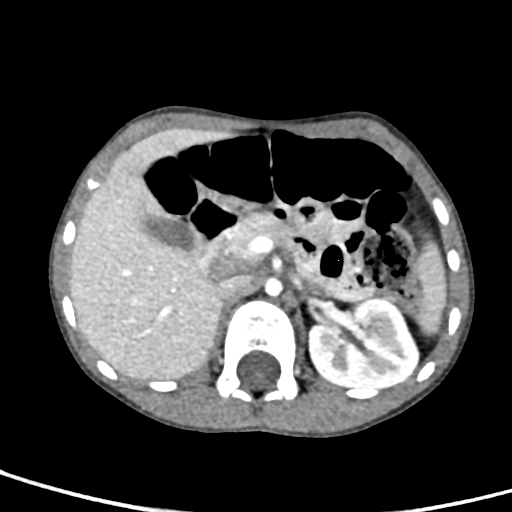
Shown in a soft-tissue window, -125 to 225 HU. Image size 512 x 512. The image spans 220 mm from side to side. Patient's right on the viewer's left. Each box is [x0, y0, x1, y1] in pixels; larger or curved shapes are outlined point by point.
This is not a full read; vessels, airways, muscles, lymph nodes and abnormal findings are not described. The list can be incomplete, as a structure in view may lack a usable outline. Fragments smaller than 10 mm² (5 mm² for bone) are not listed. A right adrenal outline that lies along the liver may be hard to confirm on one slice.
Transverse CT slice, 5 y, boy, contrast given.
Structures:
Spinal canal: outline 254,352 265,353 273,358 277,363 277,377 274,383 268,387 255,389 250,388 242,381 240,377 239,367 242,360 246,356. Liver: outline 177,128 223,131 231,135 186,143 153,156 139,177 145,193 161,212 143,210 136,218 136,227 158,246 190,257 212,284 222,303 209,352 197,369 174,379 133,377 101,357 79,327 71,290 72,253 87,203 105,183 116,160 144,138. Gallbladder at outline 144,212 167,216 190,227 197,240 197,250 193,253 184,253 161,245 147,237 138,227 138,218. Spleen: outline 431,237 435,240 443,260 447,287 447,303 442,314 439,329 435,333 424,335 418,327 423,291 418,274 417,262 425,242. The stomach is at [228, 201, 252, 212]. Pancreas at outline 258,212 268,214 283,224 287,229 287,236 283,243 279,243 267,237 254,235 248,241 249,248 257,255 257,259 252,262 235,256 230,250 230,243 235,232 242,223. The duodenum is at outline 205,196 245,216 232,233 229,241 217,254 207,274 204,273 194,258 200,245 196,232 188,222 188,216. Small intestine at outline 345,197 363,204 360,219 370,230 361,242 359,264 373,295 356,301 323,295 298,276 286,250 289,228 268,211 271,203 287,207 306,201 331,204. The large intestine is at outline 274,128 311,137 346,136 372,140 389,150 408,169 414,186 408,199 407,214 399,224 411,236 416,249 415,270 421,299 415,318 391,299 376,293 363,269 362,246 373,230 362,221 365,204 360,199 341,196 330,202 304,199 293,205 276,200 257,204 206,192 185,216 177,217 167,213 142,182 144,168 157,157 199,142 268,133. Left kidney at outline 371,299 385,300 397,308 417,349 417,363 405,379 383,388 332,383 318,372 312,361 310,330 315,325 325,326 362,353 368,354 373,348 372,336 354,319 354,314 361,303. Bones: [62, 297, 75, 325]; [63, 222, 75, 244]; [88, 179, 98, 188]; [97, 361, 116, 379]; [150, 381, 175, 391]; outline 254,301 275,306 285,314 291,325 294,343 292,375 296,393 290,399 283,396 280,399 265,398 278,389 281,366 274,355 256,348 245,353 236,365 239,381 236,388 246,393 250,399 247,401 231,393 224,397 218,389 217,383 224,369 229,323 240,307; [347, 388, 377, 398]; [417, 362, 434, 380]; [433, 199, 448, 224]; [447, 250, 459, 270]; [449, 308, 460, 334]. Skin surface: outline 175,105 208,108 274,122 340,112 365,112 385,120 413,144 441,181 457,210 467,239 474,278 473,316 465,343 449,372 432,391 383,422 341,436 212,433 181,429 156,421 112,396 82,370 62,336 50,296 48,262 56,224 76,179 102,145 133,118 150,110.